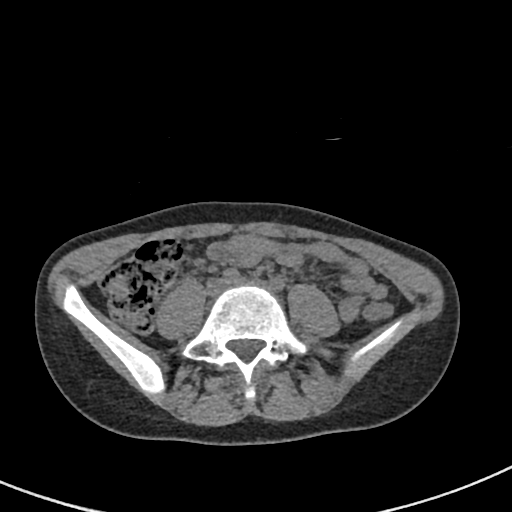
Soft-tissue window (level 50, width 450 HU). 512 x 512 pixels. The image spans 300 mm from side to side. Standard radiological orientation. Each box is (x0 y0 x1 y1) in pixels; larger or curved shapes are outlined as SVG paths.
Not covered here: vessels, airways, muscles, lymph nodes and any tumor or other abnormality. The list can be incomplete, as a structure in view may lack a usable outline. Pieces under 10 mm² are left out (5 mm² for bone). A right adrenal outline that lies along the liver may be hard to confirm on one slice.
CT, axial slice, 14 y, female.
On this slice:
- Small intestine: outline M235 233L259 235L281 243L311 244L322 241L333 244L350 257L365 260L370 266L368 274L377 284L387 285L388 292L380 299H373L366 292L365 302L356 319L351 323H344L337 303L350 292L339 284L340 275L348 271L339 263L324 261L306 252L303 254L304 264L297 267L282 265L268 256L252 267H240L210 259L202 266L194 264L195 259L205 257V250L210 243L229 238Z
- Large intestine: outline M172 237L183 241L187 260L177 279L159 300L153 332L148 336L140 335L108 316L106 299L96 280L112 264L129 257L140 243Z; (362 300 394 323)
- Skeleton: outline M70 286L75 288L84 305L98 321L120 339L145 354L154 362L161 373L163 382L161 390L151 392L143 389L125 364L102 339L64 308L66 290Z; outline M243 286L266 291L281 309L291 334L305 347L303 352H289L285 359H277L272 364L261 358L252 368L249 382L234 361L220 365L183 353L202 330L219 297L228 290Z with a hole M239 337L263 339L266 346L250 363L245 364L224 345L229 339Z; (246 388 254 397); outline M397 322H399V324L389 337L361 353L357 357H354L358 351Z
- Outer skin contour: outline M202 201L273 202L301 206L401 240L439 260L455 284L459 326L451 359L432 391L403 416L377 427L258 445L140 439L105 429L83 416L55 384L38 345L34 303L38 278L45 262L61 245L86 232L157 210Z